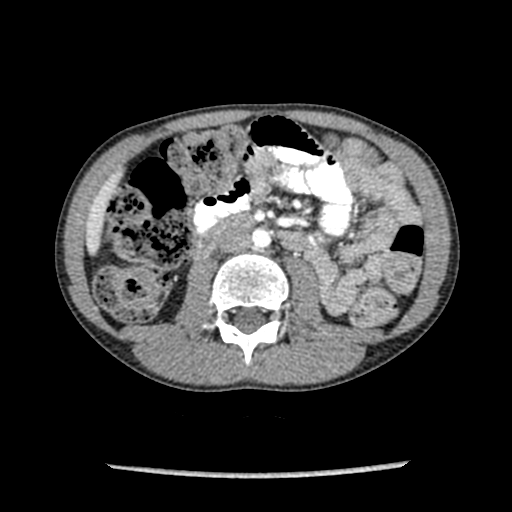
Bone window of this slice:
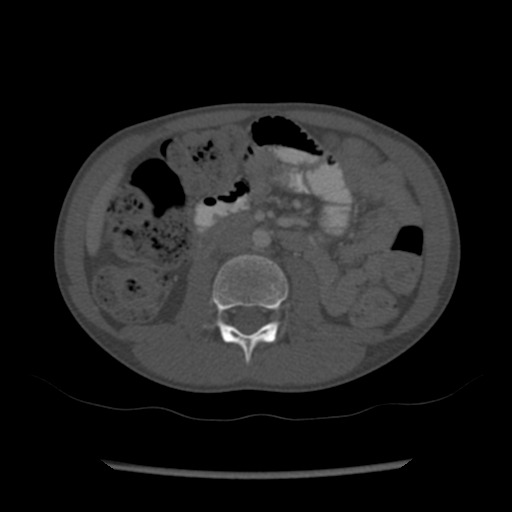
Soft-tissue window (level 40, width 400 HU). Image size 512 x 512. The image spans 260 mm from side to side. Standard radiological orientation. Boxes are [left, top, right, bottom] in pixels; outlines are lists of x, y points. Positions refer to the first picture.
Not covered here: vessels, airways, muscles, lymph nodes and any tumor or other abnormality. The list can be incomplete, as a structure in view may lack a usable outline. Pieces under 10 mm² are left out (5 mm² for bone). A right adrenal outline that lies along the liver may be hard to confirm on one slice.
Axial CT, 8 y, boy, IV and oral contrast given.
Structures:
The liver is at outline 119,166 122,167 122,171 114,190 107,200 99,236 95,244 94,251 92,254 90,254 87,250 86,236 86,227 89,211 93,201 106,180; about 2.9 cm² on this slice. Large intestine at outline 232,119 239,119 244,125 244,145 228,183 202,193 190,204 191,252 171,301 152,317 128,320 113,316 95,293 92,268 110,201 128,166 169,134; outline 407,219 418,220 427,228 425,256 421,270 401,302 384,321 369,327 360,327 352,316 352,302 387,266 390,232; about 54.7 cm² on this slice. Small intestine at outline 266,113 286,115 313,128 355,136 370,143 396,168 414,196 416,210 396,219 388,227 381,263 351,293 339,313 331,313 324,306 314,266 278,239 283,232 315,228 320,211 320,204 316,201 294,193 280,193 198,232 193,228 195,204 231,186 248,144 250,120; about 52.2 cm² on this slice. Duodenum: outline 242,214 249,215 251,219 251,225 229,225 225,227 217,236 211,253 205,259 200,260 196,258 196,249 203,235 219,224; about 2.0 cm² on this slice. Skeleton: outline 244,254 267,258 281,270 287,285 287,296 277,309 256,304 251,306 234,305 220,312 213,302 210,303 214,282 220,269 229,260; outline 219,319 225,324 234,326 244,334 251,334 263,325 276,321 278,322 276,339 273,342 269,343 259,341 251,351 250,360 247,363 245,360 244,351 240,345 232,342 225,342 222,339 220,329 216,323. Outer skin contour: outline 237,103 310,103 355,112 417,144 431,158 443,178 453,205 459,239 459,262 453,290 440,315 418,340 368,373 337,385 307,391 179,389 154,381 112,356 86,332 64,299 55,267 56,229 68,190 88,157 108,138 130,126 194,108.